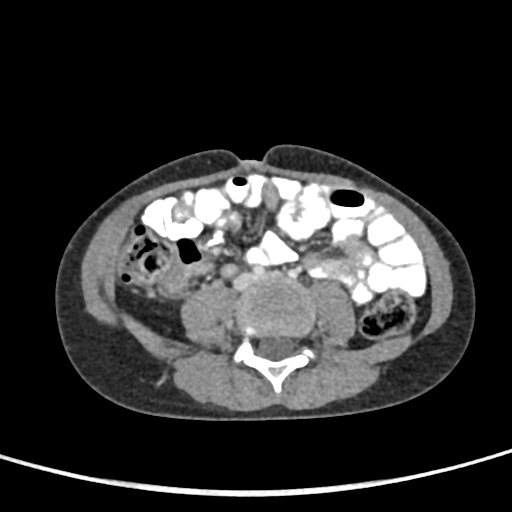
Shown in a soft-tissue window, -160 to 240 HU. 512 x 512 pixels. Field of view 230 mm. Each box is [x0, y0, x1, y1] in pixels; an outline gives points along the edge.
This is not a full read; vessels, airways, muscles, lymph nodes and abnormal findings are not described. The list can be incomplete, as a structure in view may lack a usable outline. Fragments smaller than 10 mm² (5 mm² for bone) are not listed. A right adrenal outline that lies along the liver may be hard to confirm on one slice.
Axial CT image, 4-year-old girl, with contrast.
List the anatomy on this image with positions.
| Label | Position |
|---|---|
| Large intestine | outline 138,222 141,222 158,237 168,241 173,248 173,261 170,268 157,284 149,288 126,285 119,280 117,274 118,251 127,240 131,228; [357, 289, 416, 340]; about 10.1 cm² on this slice |
| Small intestine | outline 246,173 351,187 367,193 386,208 415,240 427,269 426,293 415,297 403,287 392,286 369,303 359,306 352,302 340,283 308,274 300,261 267,267 247,264 244,261 246,250 258,243 267,229 301,255 332,249 332,234 328,227 298,243 282,231 262,206 241,209 241,231 224,245 210,249 214,266 209,271 180,293 163,289 161,284 176,261 176,248 168,238 142,220 143,209 164,194; about 43.1 cm² on this slice |
| Skeleton | outline 246,341 250,345 255,356 273,362 300,355 304,352 304,350 309,350 312,353 312,356 307,357 308,361 305,365 296,367 282,380 280,390 277,392 274,389 272,383 258,369 246,364 242,359 236,361 234,358 238,349 |
| Outer skin contour | outline 284,145 322,150 364,168 415,200 451,233 469,265 475,296 471,335 457,364 440,382 412,399 372,411 322,418 255,421 178,419 133,411 95,391 70,361 56,317 56,277 60,261 80,225 124,186 170,161 209,150 255,157 |